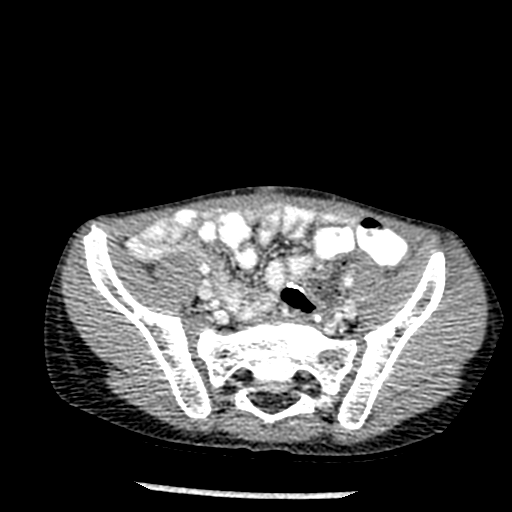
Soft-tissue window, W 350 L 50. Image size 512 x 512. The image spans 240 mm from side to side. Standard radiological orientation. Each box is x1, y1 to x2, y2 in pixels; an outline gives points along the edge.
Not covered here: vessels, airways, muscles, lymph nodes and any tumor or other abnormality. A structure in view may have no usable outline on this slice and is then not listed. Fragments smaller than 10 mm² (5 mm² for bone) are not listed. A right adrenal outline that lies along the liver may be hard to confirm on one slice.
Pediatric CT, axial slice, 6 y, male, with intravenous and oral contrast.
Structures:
The small intestine is at outline [277, 200, 301, 208, 357, 217, 349, 224, 342, 221, 318, 223, 296, 244, 276, 236, 260, 249, 259, 261, 253, 270, 242, 269, 224, 243, 199, 243, 202, 248, 221, 257, 234, 276, 249, 287, 257, 287, 263, 282, 264, 270, 276, 259, 298, 253, 312, 254, 317, 258, 305, 274, 279, 288, 269, 313, 246, 325, 239, 325, 231, 318, 213, 289, 210, 266, 202, 257, 178, 253, 145, 262, 130, 254, 125, 246, 132, 233, 182, 208, 237, 209]; about 26.2 cm² on this slice. The large intestine is at outline [363, 215, 379, 220, 405, 238, 412, 247, 410, 255, 391, 267, 381, 267, 375, 262, 349, 267, 341, 279, 343, 296, 324, 324, 314, 323, 288, 310, 280, 296, 285, 285, 304, 278, 324, 262, 361, 250, 356, 248, 320, 258, 312, 246, 313, 230, 322, 225, 353, 226]; about 14.1 cm² on this slice. Skeleton at outline [93, 225, 106, 234, 111, 266, 126, 291, 151, 311, 180, 319, 191, 362, 209, 400, 210, 410, 204, 418, 194, 418, 185, 412, 139, 329, 95, 289, 83, 242]; outline [278, 323, 307, 325, 334, 340, 355, 340, 357, 348, 351, 360, 352, 366, 334, 394, 325, 392, 320, 381, 305, 369, 297, 369, 288, 379, 280, 381, 259, 379, 249, 368, 242, 366, 217, 387, 210, 381, 207, 364, 198, 355, 197, 348, 200, 334, 205, 329, 229, 335, 261, 324, 277, 326]; outline [240, 390, 244, 391, 245, 396, 253, 406, 269, 415, 276, 414, 289, 408, 301, 398, 301, 394, 304, 394, 316, 401, 319, 400, 322, 396, 328, 396, 330, 401, 323, 401, 320, 405, 315, 405, 313, 407, 313, 411, 311, 412, 289, 415, 276, 419, 272, 422, 267, 422, 250, 411, 240, 409, 236, 405, 235, 395]; outline [435, 252, 443, 254, 445, 268, 444, 288, 438, 305, 404, 344, 362, 424, 353, 429, 344, 427, 338, 414, 362, 364, 367, 348, 364, 337, 390, 321, 404, 306]. Outer skin contour: outline [265, 185, 305, 187, 346, 196, 380, 210, 443, 226, 467, 246, 495, 293, 501, 314, 500, 326, 476, 384, 455, 415, 438, 432, 404, 447, 361, 456, 320, 457, 207, 448, 162, 441, 124, 429, 77, 409, 55, 391, 44, 355, 45, 306, 62, 250, 80, 225, 109, 212, 220, 190].